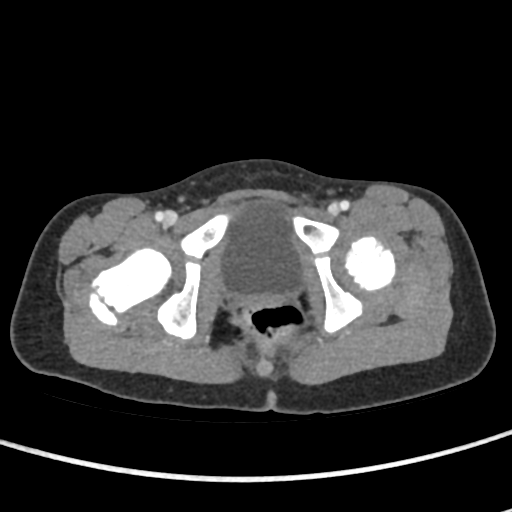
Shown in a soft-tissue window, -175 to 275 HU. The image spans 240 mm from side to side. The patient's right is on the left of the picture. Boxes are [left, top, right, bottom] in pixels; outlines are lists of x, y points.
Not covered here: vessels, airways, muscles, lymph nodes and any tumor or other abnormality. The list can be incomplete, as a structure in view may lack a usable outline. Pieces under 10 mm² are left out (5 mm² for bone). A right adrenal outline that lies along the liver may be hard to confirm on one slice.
Pediatric CT, axial slice, female, 3 years old, contrast given.
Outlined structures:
Urinary bladder: outline 253,205 277,206 287,213 304,265 304,282 294,293 231,296 222,289 219,261 230,223 239,210
Rectum: outline 270,303 294,303 298,305 304,312 307,322 277,348 274,356 263,357 256,352 249,334 238,317 238,312 245,306
Right proximal femur: outline 143,248 156,250 168,259 171,273 164,287 156,296 122,312 115,324 108,325 102,322 90,307 90,287 106,270
Left femoral head: [344, 238, 396, 290]
Other bones: outline 187,262 198,264 200,270 195,306 196,329 195,333 190,338 183,339 168,333 158,320 157,314 159,308 169,298 183,289 186,279; outline 217,215 225,215 227,217 227,224 220,240 212,247 206,249 199,258 193,255 188,255 181,246 182,240 188,234 190,234; [294, 216, 338, 254]; outline 325,256 330,259 330,271 335,282 344,292 348,292 357,299 362,306 361,313 358,316 332,332 327,331 324,327 326,318 326,297 314,261 317,257
Outer skin contour: outline 250,159 278,160 338,178 410,184 440,197 456,214 469,236 493,314 495,340 482,370 457,389 394,407 348,415 290,415 190,409 131,401 38,373 18,358 10,337 16,298 40,234 62,208 86,196 151,190 211,166